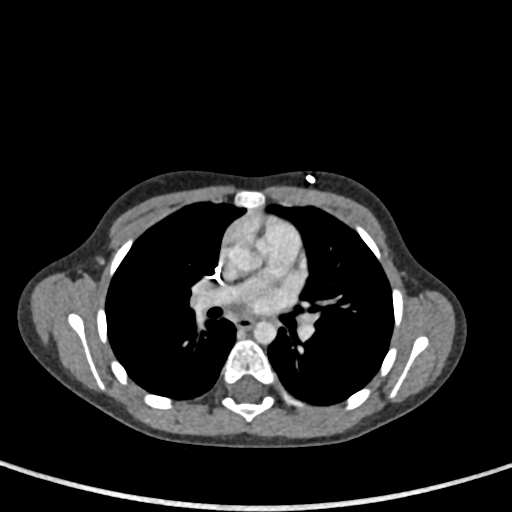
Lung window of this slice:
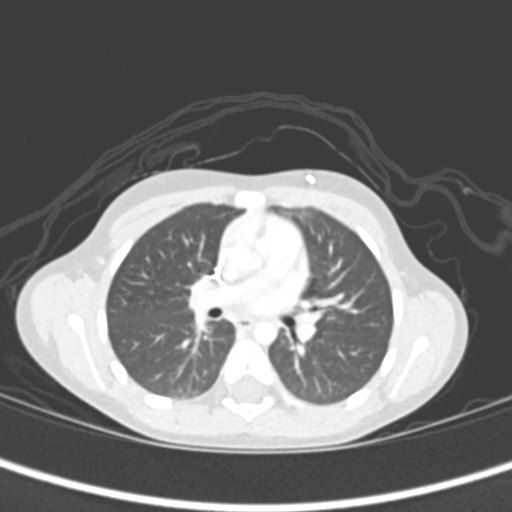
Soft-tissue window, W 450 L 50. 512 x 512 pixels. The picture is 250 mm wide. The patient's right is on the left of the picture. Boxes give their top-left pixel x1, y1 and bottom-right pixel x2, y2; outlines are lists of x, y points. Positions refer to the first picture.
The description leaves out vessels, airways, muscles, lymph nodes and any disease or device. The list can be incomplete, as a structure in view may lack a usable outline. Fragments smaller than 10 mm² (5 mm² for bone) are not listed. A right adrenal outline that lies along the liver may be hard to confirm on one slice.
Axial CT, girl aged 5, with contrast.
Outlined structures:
[{"structure": "right lung", "location": ["outline [201, 202, 227, 204, 240, 208, 242, 213, 223, 230, 213, 272, 204, 273, 188, 287, 187, 305, 195, 321, 191, 352, 196, 351, 202, 334, 209, 332, 208, 322, 211, 320, 230, 322, 235, 329, 235, 338, 217, 378, 206, 391, 192, 397, 159, 395, 137, 383, 116, 356, 108, 336, 106, 299, 112, 279, 134, 243, 165, 218]"]},
{"structure": "heart", "location": ["outline [248, 214, 268, 215, 287, 222, 301, 241, 306, 258, 306, 276, 295, 300, 283, 309, 257, 312, 244, 308, 232, 300, 220, 281, 218, 261, 224, 236, 234, 222]"]},
{"structure": "spinal canal", "location": ["x1=233 y1=374 x2=261 y2=402"]},
{"structure": "esophagus", "location": ["x1=235 y1=316 x2=255 y2=330"]},
{"structure": "left lung", "location": ["outline [274, 207, 312, 207, 344, 224, 371, 251, 389, 284, 393, 326, 381, 363, 361, 388, 334, 403, 318, 405, 295, 396, 280, 380, 268, 357, 268, 347, 281, 329, 290, 341, 292, 338, 295, 341, 291, 348, 303, 355, 305, 344, 316, 331, 315, 324, 324, 311, 320, 308, 335, 304, 342, 297, 340, 293, 327, 299, 302, 298, 310, 276, 304, 240, 294, 223, 275, 213]"]},
{"structure": "bones", "location": ["outline [72, 314, 78, 316, 83, 323, 84, 339, 87, 345, 89, 356, 97, 376, 101, 382, 102, 387, 100, 386, 94, 375, 80, 336, 71, 326, 68, 320, 69, 316]", "x1=98 y1=311 x2=105 y2=339", "x1=111 y1=242 x2=130 y2=271", "x1=112 y1=363 x2=125 y2=382", "x1=146 y1=395 x2=169 y2=409", "outline [228, 398, 236, 404, 258, 405, 266, 398, 270, 398, 272, 400, 272, 403, 263, 411, 256, 414, 252, 418, 247, 419, 240, 413, 228, 408, 224, 404, 224, 400]", "x1=226 y1=340 x2=273 y2=383", "x1=235 y1=192 x2=263 y2=207", "x1=348 y1=390 x2=368 y2=408", "x1=359 y1=229 x2=378 y2=254", "x1=382 y1=350 x2=395 y2=373", "outline [420, 337, 426, 338, 427, 344, 412, 360, 401, 383, 394, 394, 392, 394, 394, 386, 398, 383, 398, 380, 410, 359, 414, 343]", "x1=393 y1=291 x2=401 y2=322"]},
{"structure": "skin surface", "location": ["outline [185, 170, 243, 176, 321, 171, 347, 177, 373, 193, 389, 212, 414, 257, 453, 293, 463, 311, 465, 342, 455, 367, 442, 385, 411, 411, 354, 439, 318, 447, 250, 451, 181, 444, 145, 435, 109, 416, 58, 381, 33, 356, 20, 333, 18, 305, 24, 288, 40, 270, 83, 242, 110, 206, 126, 191, 154, 176]"]}]